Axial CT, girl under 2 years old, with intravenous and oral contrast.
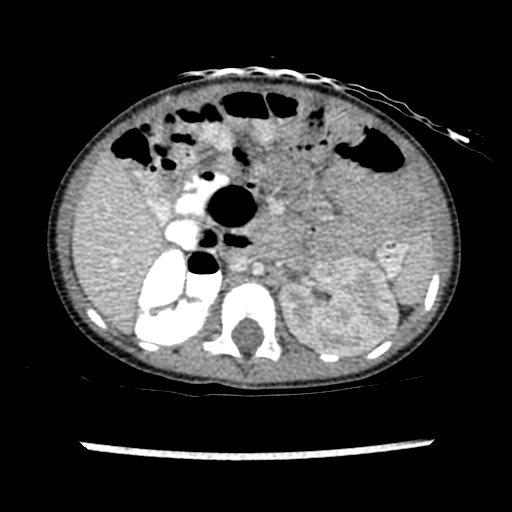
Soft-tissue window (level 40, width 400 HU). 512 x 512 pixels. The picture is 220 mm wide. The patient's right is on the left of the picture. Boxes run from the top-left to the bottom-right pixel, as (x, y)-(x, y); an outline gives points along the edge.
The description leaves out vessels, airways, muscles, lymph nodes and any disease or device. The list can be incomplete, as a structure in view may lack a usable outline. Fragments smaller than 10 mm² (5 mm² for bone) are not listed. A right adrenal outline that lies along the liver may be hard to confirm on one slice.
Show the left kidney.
Outline (346, 255) (367, 256) (383, 271) (398, 304) (398, 325) (392, 334) (361, 353) (321, 354) (290, 333) (281, 312) (279, 290) (286, 283) (308, 274) (317, 264).
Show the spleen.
Outline (425, 224) (431, 233) (435, 250) (435, 272) (420, 301) (415, 305) (407, 305) (398, 301) (393, 296) (391, 285).
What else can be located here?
Spinal canal: (231, 319)-(263, 353)
Liver: outline (105, 154) (113, 156) (133, 181) (160, 235) (160, 248) (140, 288) (135, 302) (134, 324) (127, 332) (116, 329) (98, 312) (86, 295) (72, 260) (78, 206) (98, 160)
Duodenum: (217, 229)-(258, 260)
Small intestine: outline (260, 90) (283, 90) (312, 97) (351, 111) (383, 128) (402, 149) (425, 192) (425, 215) (421, 224) (409, 237) (384, 241) (374, 249) (335, 256) (297, 275) (286, 273) (271, 261) (237, 260) (252, 258) (258, 244) (242, 231) (220, 228) (216, 235) (218, 254) (225, 261) (233, 261) (222, 267) (221, 287) (207, 310) (200, 332) (173, 345) (138, 339) (133, 334) (135, 305) (150, 264) (162, 244) (161, 231) (144, 202) (137, 182) (111, 155) (108, 144) (146, 122) (210, 96)
Large intestine: (377, 241)-(408, 279)
Skeleton: (88, 309)-(104, 327); (140, 340)-(157, 350); outline (242, 284) (260, 285) (266, 290) (273, 302) (275, 314) (273, 333) (275, 342) (279, 347) (279, 355) (275, 360) (256, 354) (264, 339) (264, 332) (259, 323) (249, 317) (247, 313) (237, 322) (230, 333) (230, 337) (238, 350) (238, 355) (234, 356) (230, 353) (221, 352) (212, 353) (204, 348) (205, 342) (212, 342) (222, 334) (222, 305) (224, 299) (233, 288); (321, 355)-(337, 362); (368, 342)-(390, 358); (425, 275)-(438, 309)
Outer skin contour: outline (271, 74) (297, 76) (357, 92) (392, 116) (427, 151) (445, 179) (459, 224) (461, 261) (451, 300) (435, 328) (406, 357) (380, 373) (349, 383) (305, 389) (236, 389) (180, 383) (127, 365) (93, 343) (76, 326) (54, 286) (46, 234) (60, 181) (76, 155) (105, 126) (161, 86) (207, 76)